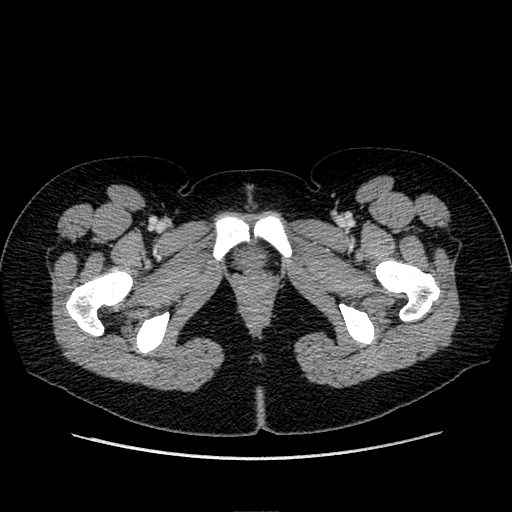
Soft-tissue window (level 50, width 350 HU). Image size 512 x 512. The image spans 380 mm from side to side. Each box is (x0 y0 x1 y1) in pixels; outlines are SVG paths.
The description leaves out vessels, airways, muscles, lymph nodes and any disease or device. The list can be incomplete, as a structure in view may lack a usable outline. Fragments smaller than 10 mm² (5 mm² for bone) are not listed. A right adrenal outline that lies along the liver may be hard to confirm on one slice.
Axial CT image, 15-year-old girl, IV and oral contrast given.
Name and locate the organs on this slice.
Right proximal femur: outline M119 271L131 277L132 283L129 290L118 302L114 304L103 303L96 309V317L103 326L102 334L95 335L87 332L78 325L67 310L66 304L68 300L79 286Z
Urinary bladder: (233 243 267 273)
Left proximal femur: outline M387 261L418 268L422 272L429 274L439 289L438 296L433 300L429 309L414 321H404L399 316V312L409 301V295L404 292H394L390 290L380 281L376 274V267L380 263Z
Other bones: (136 312 169 353); (213 217 249 259); outline M269 216L277 218L281 224L283 233L286 237L291 250V255L289 257H286L271 242L262 236L254 234V227L256 223L262 218H266Z; outline M340 304L352 307L360 312H364L367 315L374 328L373 339L369 343L360 342L350 335L339 307Z
Outer skin contour: outline M357 147L411 150L436 158L466 179L492 212L510 248L511 272L510 292L499 332L485 361L417 401L366 423L303 435L260 431L227 438L171 433L132 423L77 399L29 371L18 349L2 297L0 254L17 217L49 180L78 164L119 156L163 158L180 166L195 180L218 172L253 169L280 170L306 176L325 156Z